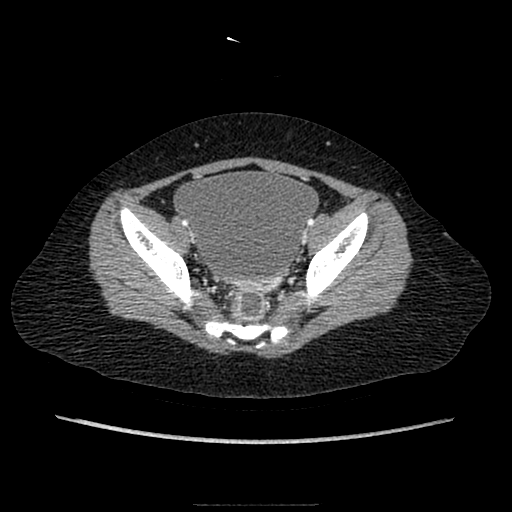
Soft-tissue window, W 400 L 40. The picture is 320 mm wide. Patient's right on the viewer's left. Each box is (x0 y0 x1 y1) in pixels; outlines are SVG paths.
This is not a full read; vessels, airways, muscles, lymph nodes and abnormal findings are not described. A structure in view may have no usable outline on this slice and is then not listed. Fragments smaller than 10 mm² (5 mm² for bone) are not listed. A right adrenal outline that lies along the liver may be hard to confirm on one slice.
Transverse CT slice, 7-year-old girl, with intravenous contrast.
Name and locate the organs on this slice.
| Structure | Location |
|---|---|
| Large intestine | (232 286 266 321) |
| Urinary bladder | outline M242 171L280 174L308 185L318 196L317 207L305 223L298 250L288 269L278 277L259 282L231 281L212 272L202 258L192 228L174 206V196L182 185Z |
| Bones | outline M125 208L183 260L189 277L188 298L186 300L175 292L169 291L167 286L131 246L121 222V212Z; outline M209 322L240 325L243 327L248 325H265L267 328L253 338L244 339L235 335L231 331L225 329L221 332L219 336L210 334L206 330V324Z; (271 327 287 342); outline M362 213L367 217V227L358 251L332 282L317 294V297L310 294L306 284V276L312 258Z |
| Skin surface | outline M236 112H269L302 118L338 132L370 150L402 176L418 203L478 260L489 281V305L451 360L427 373L394 377L329 393L246 399L208 397L109 379L38 351L24 341L12 319L14 286L74 196L105 168L157 136L195 120Z |